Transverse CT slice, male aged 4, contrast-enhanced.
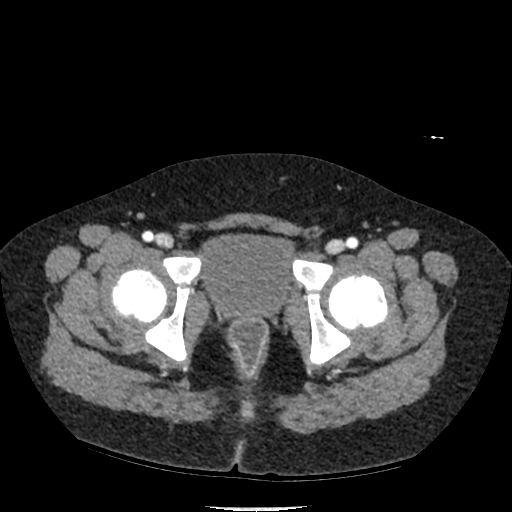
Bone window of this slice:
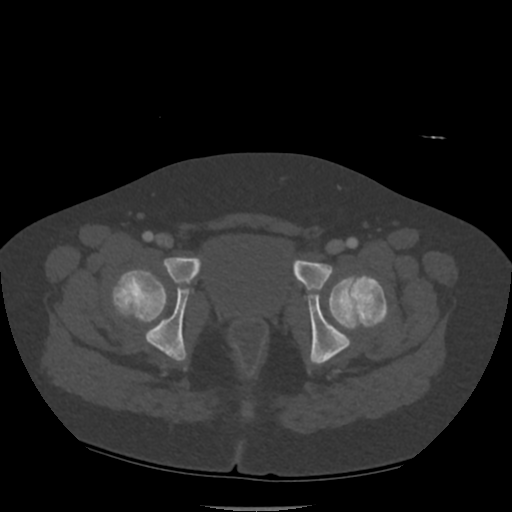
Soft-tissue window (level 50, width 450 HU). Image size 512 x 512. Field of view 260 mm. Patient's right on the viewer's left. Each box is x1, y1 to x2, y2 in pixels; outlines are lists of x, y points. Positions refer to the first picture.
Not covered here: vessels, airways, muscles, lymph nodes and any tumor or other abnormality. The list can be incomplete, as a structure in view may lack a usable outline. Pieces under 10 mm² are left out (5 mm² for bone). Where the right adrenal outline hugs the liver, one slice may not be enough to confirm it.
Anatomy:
- Urinary bladder: outline [224, 235, 267, 236, 293, 244, 287, 295, 282, 306, 272, 315, 226, 316, 215, 308, 204, 284, 202, 247, 209, 238]
- Rectum: outline [245, 316, 260, 318, 267, 327, 267, 335, 259, 361, 253, 374, 248, 378, 242, 371, 228, 337, 228, 331, 231, 324, 238, 318]
- Right femoral head: outline [135, 270, 144, 270, 151, 273, 161, 283, 165, 291, 165, 302, 162, 309, 149, 321, 143, 321, 133, 316, 124, 315, 116, 309, 113, 303, 112, 292, 120, 277]
- Left femoral head: outline [363, 275, 372, 278, 381, 287, 386, 301, 386, 314, 375, 325, 365, 327, 359, 323, 352, 328, 336, 319, 330, 309, 329, 299, 333, 288, 340, 281, 350, 276, 358, 277]
- Other bones: outline [178, 286, 189, 289, 182, 319, 182, 336, 186, 356, 184, 359, 179, 361, 170, 357, 149, 343, 145, 338, 145, 334, 149, 329, 158, 324, 162, 319, 168, 318, 173, 313, 177, 297, 176, 289]; outline [173, 257, 196, 257, 199, 259, 199, 271, 189, 283, 176, 283, 167, 272, 163, 264, 163, 261, 166, 258]; outline [298, 259, 311, 262, 318, 262, 331, 266, 332, 272, 319, 290, 308, 290, 295, 277, 293, 273, 293, 263, 295, 260]; outline [310, 293, 317, 293, 319, 295, 320, 309, 324, 318, 328, 323, 343, 333, 350, 341, 350, 344, 347, 347, 320, 364, 313, 363, 309, 357, 312, 330, 309, 317, 308, 300, 306, 297]
- Skin surface: outline [238, 153, 298, 154, 343, 166, 402, 196, 466, 222, 486, 235, 510, 258, 510, 300, 478, 380, 447, 424, 410, 457, 369, 469, 298, 477, 161, 465, 84, 441, 58, 417, 34, 382, 1, 300, 1, 244, 43, 218, 164, 167, 197, 158]